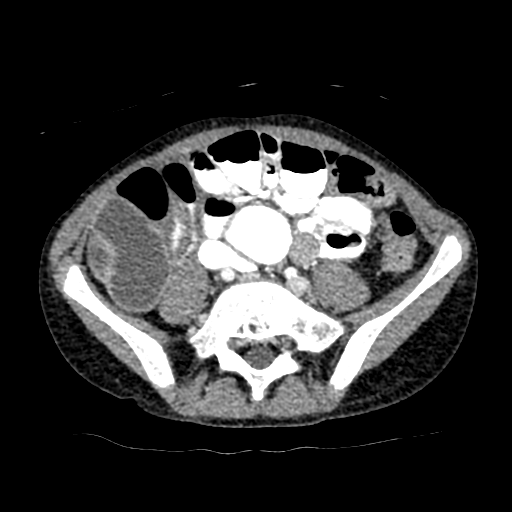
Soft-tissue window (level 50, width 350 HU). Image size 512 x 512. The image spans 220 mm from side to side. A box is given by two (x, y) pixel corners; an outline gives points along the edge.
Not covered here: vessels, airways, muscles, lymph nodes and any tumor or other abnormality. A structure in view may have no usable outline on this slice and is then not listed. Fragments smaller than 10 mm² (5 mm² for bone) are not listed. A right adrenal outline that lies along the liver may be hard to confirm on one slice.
Axial CT image, male, 7 years old, with intravenous contrast.
On this slice:
Small bowel: outline (246, 129) (256, 129) (320, 151) (326, 171) (327, 193) (334, 197) (352, 197) (373, 213) (373, 227) (367, 236) (362, 257) (322, 256) (302, 267) (285, 257) (271, 265) (261, 265) (256, 272) (240, 272) (231, 266) (214, 271) (198, 261) (172, 269) (173, 207) (162, 167) (175, 158)
Large bowel: outline (143, 164) (158, 170) (167, 191) (171, 211) (170, 268) (167, 284) (157, 303) (147, 311) (131, 312) (112, 299) (93, 272) (87, 256) (87, 238) (94, 214) (108, 192); outline (322, 148) (353, 156) (373, 167) (395, 189) (396, 194) (393, 205) (391, 207) (377, 206) (373, 208) (354, 195) (334, 195) (330, 193) (328, 191) (326, 160) (322, 153); (376, 209)-(417, 272)
Bone: outline (74, 265) (78, 267) (92, 293) (111, 312) (159, 344) (171, 371) (172, 383) (164, 387) (154, 383) (127, 341) (97, 315) (64, 291) (67, 273) (70, 267); outline (260, 281) (286, 289) (314, 310) (336, 321) (342, 333) (319, 351) (299, 349) (298, 342) (286, 333) (262, 339) (231, 336) (226, 341) (227, 347) (252, 368) (262, 370) (285, 352) (298, 367) (272, 380) (264, 388) (262, 397) (256, 400) (252, 386) (239, 372) (223, 369) (214, 353) (200, 356) (190, 339) (202, 328) (224, 291) (238, 284); outline (448, 236) (454, 236) (461, 247) (459, 261) (382, 328) (356, 374) (341, 389) (335, 388) (330, 380) (350, 338) (363, 324) (388, 312) (414, 290) (428, 272)
Body surface (skin): outline (280, 114) (308, 116) (348, 133) (398, 166) (469, 228) (477, 254) (476, 294) (464, 336) (446, 367) (425, 387) (395, 404) (360, 415) (299, 427) (226, 428) (167, 419) (87, 381) (59, 350) (42, 310) (40, 259) (55, 222) (99, 177) (174, 128) (210, 118) (252, 120)